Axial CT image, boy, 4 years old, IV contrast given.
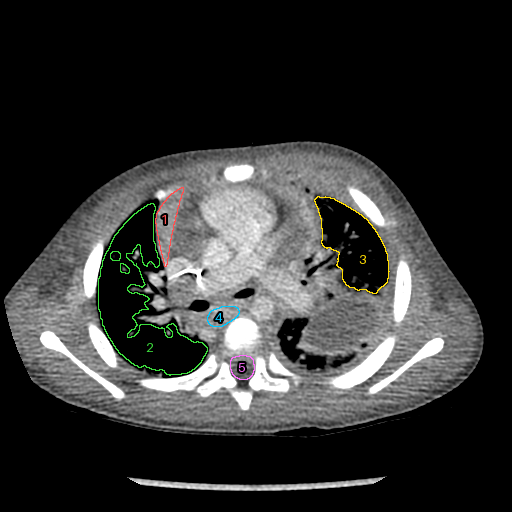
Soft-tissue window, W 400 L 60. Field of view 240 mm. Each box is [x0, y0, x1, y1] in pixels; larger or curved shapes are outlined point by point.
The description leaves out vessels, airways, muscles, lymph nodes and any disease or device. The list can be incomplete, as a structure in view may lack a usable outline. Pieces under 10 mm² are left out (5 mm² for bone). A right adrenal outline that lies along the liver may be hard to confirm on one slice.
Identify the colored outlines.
1: thymus
2: right lung
3: left lung
4: esophagus
5: spinal canal
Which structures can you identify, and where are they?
Spinal canal: outline 239,355 250,356 253,359 254,370 252,375 247,379 239,379 235,377 231,372 230,360 232,357
Right lung: outline 150,203 155,206 153,240 159,265 155,267 150,261 144,265 138,244 132,253 126,254 136,263 145,284 142,287 131,284 127,289 149,298 144,303 148,309 142,309 132,317 137,325 127,336 133,336 140,324 151,324 164,328 170,337 172,332 166,326 173,323 181,335 207,347 201,362 187,373 169,375 161,369 144,365 138,367 131,363 108,337 98,309 98,278 104,255 123,224
Left lung: outline 317,196 334,198 345,204 366,218 377,232 387,253 389,271 387,282 376,293 365,289 357,290 343,281 342,270 336,265 339,253 324,247 321,243 321,219 314,201
Heart: outline 232,182 254,182 271,188 299,212 309,240 299,276 286,289 272,291 254,286 228,289 212,277 193,250 189,217 196,193 204,186
Thymus: outline 181,187 183,187 183,192 179,201 173,225 167,264 166,266 164,266 156,230 156,213 166,198 171,193
Esophagus: outline 221,306 235,306 238,308 239,313 234,319 222,326 210,325 207,321 207,316 209,312
Bones: outline 45,331 53,332 73,356 91,370 120,389 123,393 123,397 117,398 113,396 103,385 85,372 65,354 47,348 40,340 41,334; outline 100,241 102,245 102,254 97,272 94,292 88,297 84,294 83,270 89,255 94,247; outline 90,324 94,325 105,336 110,344 116,358 116,365 114,367 108,365 94,347 89,335; outline 211,355 215,356 215,362 217,364 215,370 211,374 204,377 192,389 177,389 173,391 163,391 150,388 142,384 142,380 159,378 177,378 191,374 201,367; outline 223,362 228,365 229,372 236,382 235,385 231,388 222,386 207,396 202,396 197,389 200,386 212,380 218,374; [224, 165, 253, 181]; outline 239,317 248,318 254,322 258,328 257,332 259,336 255,340 255,343 252,344 252,347 249,347 247,349 243,347 239,350 233,350 226,345 225,334 227,327 231,322; [231, 390, 251, 409]; outline 257,357 260,357 264,360 265,370 271,378 287,380 289,387 286,391 272,391 264,389 255,390 250,386 249,381 255,373; outline 271,354 273,354 276,359 289,372 302,378 302,380 296,386 294,385 288,375 274,372 270,368 269,357; outline 388,337 394,338 393,347 381,366 369,377 349,388 336,387 330,382 332,379 341,376 359,365; outline 350,188 360,191 369,198 379,210 384,219 383,225 378,225 375,223 359,207 350,194; outline 436,337 439,337 443,340 443,346 438,352 416,361 387,385 374,393 370,393 369,389 372,386 391,375 416,354 426,343; outline 400,261 405,262 409,269 411,290 406,312 403,318 397,322 394,319 393,304 395,294 396,273
Skin surface: outline 290,141 326,142 353,150 377,165 405,196 468,294 480,319 481,352 474,368 460,384 419,408 349,429 305,429 248,436 176,433 119,423 58,399 33,379 14,339 6,312 6,297 81,202 113,177 154,158 190,150